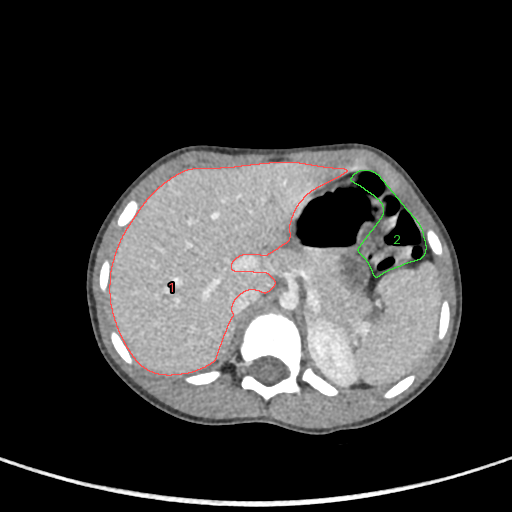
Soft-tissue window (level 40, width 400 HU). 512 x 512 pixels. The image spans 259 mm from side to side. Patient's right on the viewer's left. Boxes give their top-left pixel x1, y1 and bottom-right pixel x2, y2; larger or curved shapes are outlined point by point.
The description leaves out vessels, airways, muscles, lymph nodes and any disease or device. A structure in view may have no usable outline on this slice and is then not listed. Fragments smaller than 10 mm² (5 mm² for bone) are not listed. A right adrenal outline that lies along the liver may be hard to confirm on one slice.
CT, axial slice, girl aged 5, with contrast.
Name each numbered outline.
1: liver
2: large bowel
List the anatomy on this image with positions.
Vertebral canal: x1=252 y1=356 x2=286 y2=384
Liver: outline [269, 162, 299, 162, 347, 171, 303, 198, 291, 218, 290, 237, 286, 243, 267, 255, 243, 254, 232, 262, 233, 270, 266, 272, 275, 284, 265, 293, 246, 290, 234, 300, 231, 307, 233, 316, 213, 362, 181, 374, 166, 375, 147, 370, 126, 347, 110, 304, 111, 266, 126, 228, 146, 199, 164, 182, 184, 170]
Spleen: outline [426, 260, 435, 267, 440, 283, 439, 313, 432, 342, 420, 362, 405, 377, 386, 387, 370, 385, 362, 376, 356, 350, 385, 309, 376, 289, 388, 274, 404, 268, 416, 269]
Stomach: outline [339, 181, 351, 183, 372, 197, 379, 205, 380, 214, 353, 249, 343, 252, 318, 252, 307, 249, 296, 241, 292, 233, 296, 212, 308, 198]
Pancreas: outline [284, 248, 336, 255, 337, 276, 340, 285, 350, 294, 367, 298, 372, 304, 372, 309, 360, 324, 355, 339, 346, 329, 322, 316, 318, 287, 309, 272, 295, 268, 277, 269, 273, 265, 272, 256]
Small bowel: x1=338 y1=252 x2=370 y2=294
Large bowel: outline [359, 170, 371, 170, 380, 176, 419, 223, 426, 245, 425, 253, 420, 259, 390, 269, 377, 277, 373, 275, 368, 263, 357, 249, 381, 217, 383, 207, 372, 194, 350, 180]
Right adrenal: x1=218 y1=317 x2=236 y2=359
Left adrenal: x1=303 y1=302 x2=316 y2=321
Left kidney: outline [315, 318, 334, 324, 351, 338, 353, 341, 353, 355, 359, 366, 358, 381, 345, 386, 337, 385, 330, 381, 319, 369, 310, 353, 306, 337, 306, 325]
Bone: x1=100 y1=263 x2=109 y2=288; x1=112 y1=334 x2=130 y2=361; x1=118 y1=202 x2=136 y2=225; x1=188 y1=372 x2=217 y2=384; outline [266, 314, 283, 316, 295, 326, 299, 335, 300, 349, 299, 370, 295, 378, 297, 390, 280, 392, 267, 398, 252, 389, 246, 389, 242, 385, 246, 377, 251, 377, 265, 386, 273, 386, 290, 375, 289, 368, 278, 357, 262, 355, 248, 361, 242, 354, 242, 345, 248, 327, 256, 318]; outline [307, 370, 310, 370, 332, 386, 336, 390, 335, 394, 326, 395, 306, 381, 303, 378, 303, 374]; x1=386 y1=377 x2=413 y2=397; x1=428 y1=232 x2=441 y2=253; x1=440 y1=304 x2=449 y2=335
Body surface (skin): outline [341, 143, 371, 146, 392, 158, 421, 191, 451, 240, 461, 279, 461, 317, 451, 353, 436, 377, 416, 397, 387, 417, 363, 427, 333, 433, 303, 433, 266, 423, 195, 423, 171, 415, 142, 398, 107, 362, 96, 341, 88, 309, 86, 279, 90, 253, 102, 223, 118, 198, 151, 164, 180, 148, 196, 145, 291, 148]